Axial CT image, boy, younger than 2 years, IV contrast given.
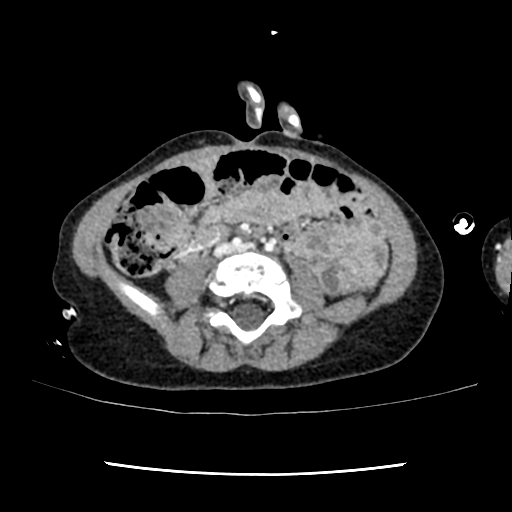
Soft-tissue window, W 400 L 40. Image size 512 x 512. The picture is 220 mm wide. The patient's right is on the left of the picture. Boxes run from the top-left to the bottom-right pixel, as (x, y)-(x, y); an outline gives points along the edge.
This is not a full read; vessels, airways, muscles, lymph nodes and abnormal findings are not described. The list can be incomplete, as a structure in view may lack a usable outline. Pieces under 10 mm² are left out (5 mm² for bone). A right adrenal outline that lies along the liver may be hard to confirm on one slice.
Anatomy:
[{"structure": "large intestine", "location": ["outline (124, 203) (148, 216) (166, 237) (177, 242) (178, 246) (174, 255) (153, 274) (131, 277) (124, 273) (113, 263) (103, 240) (108, 223) (117, 208)", "(340, 272)-(378, 295)"]},
{"structure": "small intestine", "location": ["outline (239, 147) (263, 148) (286, 156) (315, 160) (354, 178) (385, 231) (389, 260) (384, 276) (381, 279) (370, 270) (346, 272) (338, 294) (332, 297) (322, 290) (302, 262) (282, 250) (272, 224) (261, 237) (254, 238) (248, 221) (238, 223) (226, 240) (198, 253) (173, 259) (178, 252) (179, 241) (166, 235) (152, 217) (125, 202) (124, 198) (143, 178) (162, 167)"]},
{"structure": "bones", "location": ["(124, 286)-(156, 312)", "outline (242, 253) (262, 256) (277, 264) (285, 276) (291, 299) (300, 309) (297, 316) (281, 324) (269, 325) (248, 342) (239, 339) (225, 325) (214, 325) (210, 321) (213, 314) (221, 312) (230, 317) (240, 329) (249, 332) (256, 330) (275, 308) (273, 301) (259, 291) (239, 291) (230, 295) (219, 295) (212, 290) (211, 285) (216, 281) (216, 272) (220, 263)", "(249, 88)-(258, 100)", "(256, 110)-(261, 117)"]},
{"structure": "skin surface", "location": ["outline (239, 78) (248, 78) (261, 87) (269, 107) (263, 115) (263, 126) (267, 130) (280, 127) (279, 111) (290, 112) (309, 133) (382, 180) (415, 211) (435, 242) (443, 268) (443, 287) (433, 318) (417, 344) (392, 365) (317, 385) (289, 389) (164, 391) (103, 377) (83, 365) (68, 343) (68, 329) (82, 313) (59, 295) (54, 283) (54, 264) (64, 221) (89, 194) (179, 136) (202, 130) (243, 135) (248, 130) (249, 119) (245, 102) (235, 89)", "(482, 226)-(510, 292)"]}]